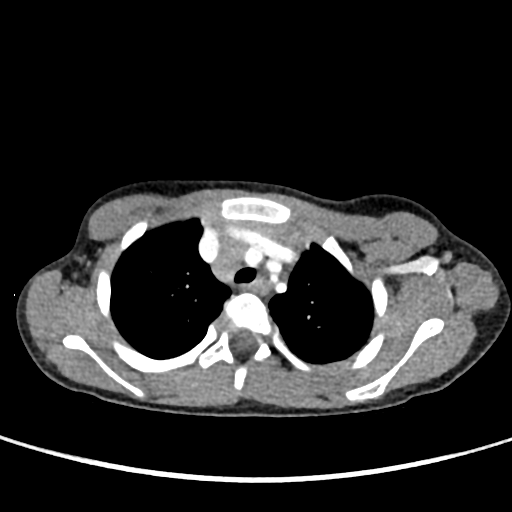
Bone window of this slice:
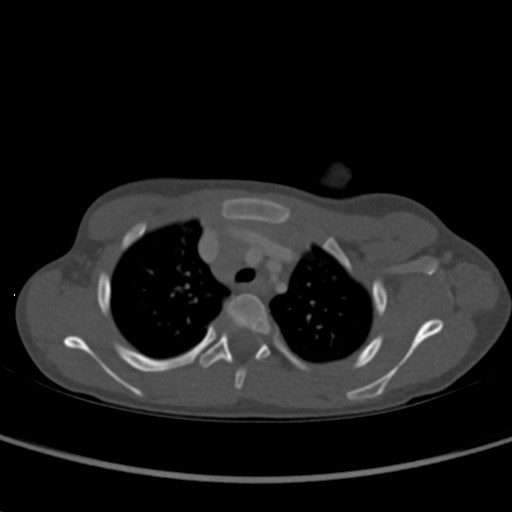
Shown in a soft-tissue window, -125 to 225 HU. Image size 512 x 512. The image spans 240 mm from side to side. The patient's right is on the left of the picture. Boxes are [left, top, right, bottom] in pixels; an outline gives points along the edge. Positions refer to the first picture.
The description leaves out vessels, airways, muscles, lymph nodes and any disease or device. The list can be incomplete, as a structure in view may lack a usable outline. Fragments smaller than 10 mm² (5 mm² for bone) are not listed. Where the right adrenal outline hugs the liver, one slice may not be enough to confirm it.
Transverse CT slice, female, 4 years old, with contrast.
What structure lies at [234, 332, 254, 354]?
Vertebral canal.
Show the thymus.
Outline 287,226 294,227 302,235 301,240 297,244 288,243 276,239 260,231 261,229 276,229.
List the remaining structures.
- Right lung: outline 191,220 197,221 201,228 197,255 229,293 221,300 219,312 206,325 203,336 194,345 169,357 151,357 135,347 114,320 112,275 123,254 148,233
- Esophagus: [239, 280, 269, 295]
- Left lung: outline 314,246 328,254 360,284 371,302 371,323 363,342 348,355 330,361 308,361 293,351 270,311 270,301 288,290 294,269
- Bone: outline 68,335 79,336 103,363 124,381 139,389 142,395 139,396 135,394 115,380 103,369 93,357 85,351 76,348 66,347 63,343 63,340; outline 101,272 104,272 109,279 110,293 108,310 106,315 101,311 97,300 97,284; outline 211,325 213,326 216,333 215,338 197,355 191,363 187,363 161,372 145,372 131,366 120,357 114,347 114,344 117,343 153,360 170,360 177,358 193,349 202,341 208,332 208,328; [121, 222, 146, 248]; outline 224,332 227,334 228,349 232,356 232,361 228,362 223,359 219,359 207,367 203,367 199,362 200,356 213,346 220,339; outline 237,198 258,198 275,202 287,208 289,210 289,216 285,221 279,223 252,219 229,219 224,217 222,215 223,202 225,200; outline 242,294 252,294 262,303 265,308 267,321 270,327 269,332 265,334 253,331 248,327 238,326 228,315 226,311 227,304 233,298; [234, 368, 245, 389]; [254, 343, 269, 360]; outline 276,333 278,340 284,347 295,358 304,364 308,368 307,369 301,369 297,367 276,346 274,343 274,335; [323, 237, 351, 270]; outline 433,318 437,318 443,322 443,327 441,330 436,334 426,338 413,351 390,378 383,391 379,395 362,399 349,399 347,397 346,393 350,390 365,386 375,381 394,367 409,349 419,327 425,321; outline 380,334 383,338 377,353 364,366 354,367 353,365 360,352 375,337; [372, 279, 387, 315]
- Body surface (skin): outline 167,178 246,180 317,192 391,194 412,200 476,247 493,264 510,287 510,323 488,350 447,386 395,409 369,415 336,419 176,417 124,409 68,389 48,377 26,349 17,323 20,294 34,274 70,247 87,211 100,197 129,183